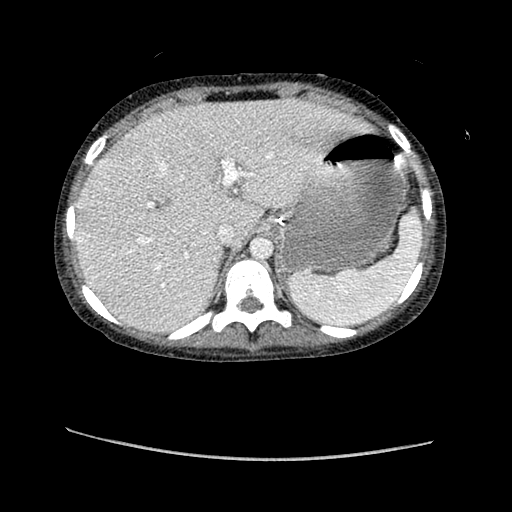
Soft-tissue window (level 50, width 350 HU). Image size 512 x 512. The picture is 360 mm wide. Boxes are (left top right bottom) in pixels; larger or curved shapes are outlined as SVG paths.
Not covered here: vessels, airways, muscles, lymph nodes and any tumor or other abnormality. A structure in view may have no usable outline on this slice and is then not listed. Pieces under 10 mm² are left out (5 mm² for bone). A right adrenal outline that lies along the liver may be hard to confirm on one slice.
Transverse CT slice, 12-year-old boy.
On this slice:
- Liver: outline M250 100H301L326 104L355 114L375 128L346 135L332 143L317 161L289 211L278 208L265 211L240 244L222 251L211 293L197 317L164 333L133 327L102 303L78 260L74 228L78 198L86 178L98 159L120 136L154 116L190 105Z
- Spinal canal: outline M247 296H254L258 299L259 306L256 311L247 312L243 311L240 308L239 304L241 299Z
- Esophagus: outline M272 212H284L286 214V220L283 231L278 237L270 236L266 233L264 229V219L268 214Z
- Stomach: outline M366 133L383 134L397 147L408 176L405 205L388 244L372 260L353 267L336 270L286 268L282 263L281 246L291 212L320 162L340 141Z
- Spleen: outline M412 209L421 219L419 253L401 291L384 311L360 323L334 326L313 320L297 307L288 289V279L294 272L310 271L333 276L344 270L370 267L394 251L399 238V220Z
- Skeleton: outline M71 206L73 207L74 211V229L72 237L68 235L66 229V215L68 209Z; outline M84 286H86L93 292L117 322L105 318L88 303L82 291V288Z; outline M105 136V142L103 147L91 161L92 162L87 163L85 159L88 151L97 140Z; outline M208 313L211 314L209 321L198 330L183 338H170L171 334L176 330L186 326L198 317L204 316Z; outline M244 261H253L258 265L266 266L265 269L273 288V304L279 312L290 314V324L288 326H284L272 319H266L261 321L253 330H250L240 321H232L219 331L214 330L212 326L214 317L227 307L228 299L225 289L227 274L236 263Z with a hole M250 287L253 294L265 306L262 310L253 313L240 311L235 306L246 295L245 291Z; outline M325 325L348 328L353 330L354 333L347 337H335L325 333L322 330V328Z; outline M390 126H392L405 137L409 144L408 152H406L394 139L390 132Z; outline M418 264H421L420 278L412 292L403 301L400 302L398 300L401 297L403 288Z; outline M424 190L428 192L431 202V213L429 218L426 217L423 210L422 193Z
- Outer skin contour: outline M248 72H299L346 80L380 99L411 131L433 165L445 207V255L435 291L424 309L402 328L375 343L336 355L263 361H196L145 353L116 343L76 314L56 272L54 224L70 164L103 115L136 90L156 82L188 76Z